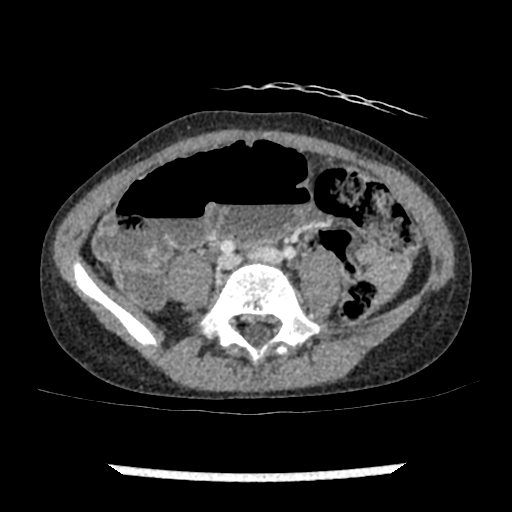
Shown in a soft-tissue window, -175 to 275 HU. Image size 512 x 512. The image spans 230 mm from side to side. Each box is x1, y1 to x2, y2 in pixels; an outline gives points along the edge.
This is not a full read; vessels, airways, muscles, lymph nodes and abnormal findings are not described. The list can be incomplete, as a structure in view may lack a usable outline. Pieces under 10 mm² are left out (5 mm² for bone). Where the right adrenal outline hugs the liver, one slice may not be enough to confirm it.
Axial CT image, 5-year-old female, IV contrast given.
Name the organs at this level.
Small intestine and large intestine.
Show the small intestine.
At x1=205 y1=204 x2=222 y2=240; outline [368, 245, 376, 246, 392, 256, 406, 255, 413, 260, 401, 289, 392, 299, 378, 307, 376, 307, 376, 305, 379, 299, 379, 284, 373, 278, 362, 277, 364, 269, 356, 256, 356, 252, 360, 248]; 4.8 cm².
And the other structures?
- Large intestine: outline [254, 138, 277, 140, 302, 151, 311, 170, 308, 180, 311, 192, 317, 173, 329, 166, 352, 166, 377, 177, 391, 189, 416, 222, 421, 242, 414, 256, 393, 254, 374, 243, 355, 250, 355, 259, 362, 269, 359, 277, 377, 284, 373, 308, 357, 323, 345, 324, 340, 316, 342, 277, 337, 259, 322, 249, 308, 250, 303, 243, 304, 234, 309, 229, 331, 227, 335, 220, 333, 215, 327, 215, 325, 222, 300, 225, 289, 234, 274, 239, 237, 241, 230, 237, 218, 238, 217, 229, 224, 221, 224, 211, 211, 201, 203, 216, 207, 241, 178, 251, 168, 259, 167, 300, 157, 311, 147, 311, 131, 301, 118, 288, 110, 266, 94, 255, 91, 240, 98, 223, 112, 210, 121, 192, 136, 176, 184, 154, 224, 142]; 61.3 cm²
- Bones: outline [76, 263, 78, 263, 83, 268, 91, 280, 104, 294, 128, 312, 149, 331, 155, 340, 155, 344, 143, 344, 139, 342, 109, 309, 84, 293, 78, 287, 74, 277, 74, 265]; outline [258, 263, 280, 272, 290, 286, 292, 296, 302, 313, 319, 330, 295, 345, 284, 341, 270, 342, 282, 326, 279, 318, 270, 313, 233, 315, 228, 320, 229, 325, 258, 354, 267, 346, 254, 360, 244, 346, 236, 343, 223, 346, 216, 331, 209, 336, 205, 333, 202, 321, 216, 303, 230, 276, 246, 265]; x1=277 y1=346 x2=286 y2=353
- Skin surface: outline [210, 110, 301, 112, 338, 122, 394, 150, 437, 188, 463, 228, 469, 249, 471, 281, 461, 325, 448, 347, 435, 360, 399, 381, 345, 393, 283, 399, 194, 400, 147, 395, 117, 387, 92, 374, 63, 349, 46, 318, 40, 286, 42, 247, 54, 216, 86, 180, 141, 138, 175, 119]